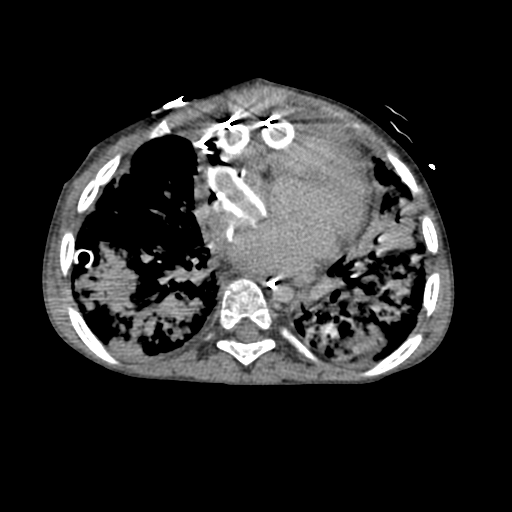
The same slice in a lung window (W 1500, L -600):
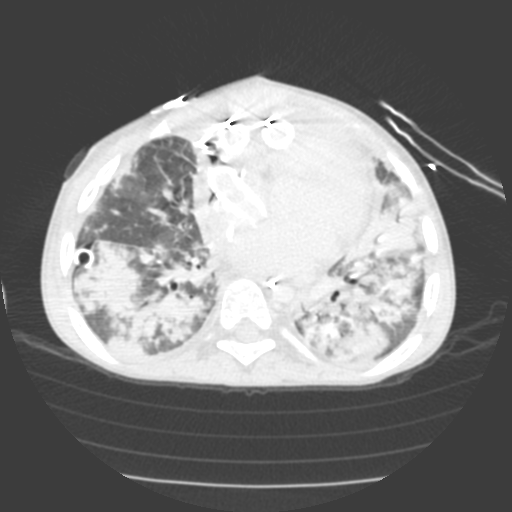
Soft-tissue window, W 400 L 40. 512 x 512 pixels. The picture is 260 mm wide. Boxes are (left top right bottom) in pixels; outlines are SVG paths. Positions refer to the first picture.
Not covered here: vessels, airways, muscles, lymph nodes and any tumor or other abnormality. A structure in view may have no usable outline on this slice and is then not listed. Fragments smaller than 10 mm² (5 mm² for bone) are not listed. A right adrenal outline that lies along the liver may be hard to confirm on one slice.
CT, axial slice, 6 y, male, IV contrast given.
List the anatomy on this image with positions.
Right lung: outline M168 135L189 141L196 155L191 212L207 253L204 264L200 265L196 256H189L191 266L188 269L176 264L165 269L157 281L162 286H168L172 280L196 286L213 281L217 287L214 305L200 328L189 337V324L204 307L199 297L190 298L177 289L159 301L152 297L146 305L140 306L136 296L139 275L128 266L130 257L124 248L106 241L98 243L97 252L76 245L78 233L85 219L96 209L105 187L111 182L116 186L130 172L132 157L142 145Z with a hole M158 247L162 250L156 254L160 262L145 264L140 260L142 249L151 253Z; outline M96 307H104L112 318V326L115 330V333L106 343L103 342L93 332L84 318L85 314L92 311Z; outline M158 327L172 342L180 341L181 343L178 346L166 351H160L154 354H149L146 352L145 347L152 341L154 332Z
Heart: outline M241 109H291L316 116L350 134L363 154L370 187L366 221L344 252L306 285L300 286L276 271L256 274L239 270L224 261L212 247L208 209L217 197L206 171L202 140L218 120Z
Spinal canal: outline M245 319L251 320L258 327L259 334L257 338L253 341H241L234 333V327L236 324Z
Esophagus: (260 274 283 291)
Left lung: outline M417 243L423 244L426 255L422 306L415 327L391 353L377 357L382 338L371 324L355 327L345 337L332 323L313 326L303 335L296 331L294 320L302 310L325 297L334 287L326 270L337 259L371 250L383 254L410 248Z
Skeleton: outline M66 234L71 235L73 238V256L68 268L64 271L60 263V249L62 239Z; outline M70 310H74L78 313L91 333L112 358V361H107L103 359L93 352L85 344L72 324L69 315Z; outline M114 158H117L118 162L113 173L104 183H102L98 187L97 192L89 205L82 210L79 209L78 203L84 189L96 177L98 172Z; (153 123 167 135); (206 334 211 339); outline M263 340H271L273 342V346L270 349L259 354L248 363H243L233 354L220 348L218 345L221 341L250 344L260 342Z; outline M241 280H247L253 283L261 293L264 306L269 316V323L266 327L260 326L251 318L246 316H242L230 327H226L223 324L222 295L224 289L228 285Z; outline M283 330L288 331L306 349L309 355H307L294 346L284 336L282 332Z; outline M415 336H419V343L404 360L397 365L380 373H369L405 342Z; (390 156 416 190); (422 218 437 251); outline M435 274L439 278V286L435 306L433 310L429 312L424 304V292L428 279Z
Outer skin contour: outline M250 79L269 80L320 94L357 110L391 134L423 175L441 216L449 245L453 307L442 340L415 365L366 383L233 385L151 379L118 373L92 361L71 347L54 328L42 290L46 239L60 193L88 153L108 136L169 102L196 98Z